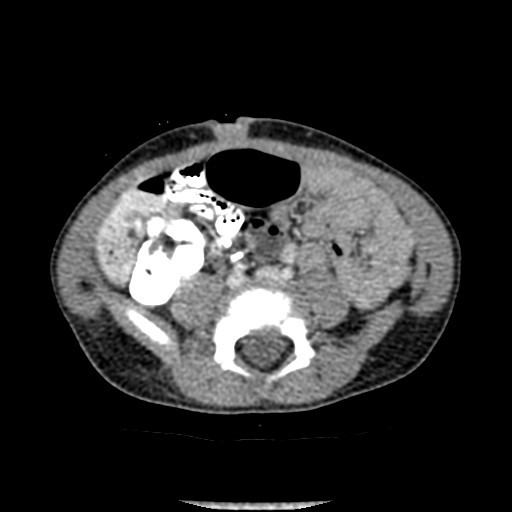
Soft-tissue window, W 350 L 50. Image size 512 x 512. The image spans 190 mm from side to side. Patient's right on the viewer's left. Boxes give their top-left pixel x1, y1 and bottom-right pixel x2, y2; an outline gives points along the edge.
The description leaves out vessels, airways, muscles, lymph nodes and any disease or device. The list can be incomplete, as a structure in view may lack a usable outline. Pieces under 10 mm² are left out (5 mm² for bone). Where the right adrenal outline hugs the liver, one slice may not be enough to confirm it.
Axial CT, male under 2 years old, IV and oral contrast given.
Outlined structures:
- Large intestine: outline [151, 173, 160, 174, 164, 179, 165, 205, 144, 218, 143, 236, 135, 252, 129, 279, 124, 287, 117, 287, 104, 277, 96, 263, 93, 252, 96, 237, 103, 221, 122, 193, 133, 183]; outline [237, 146, 261, 148, 300, 161, 303, 175, 297, 195, 273, 207, 252, 209, 232, 203, 214, 193, 206, 183, 204, 161, 213, 152]; x1=279 y1=242 x2=296 y2=263
- Small intestine: outline [196, 160, 202, 162, 203, 181, 211, 194, 232, 206, 256, 213, 275, 210, 298, 198, 304, 190, 308, 162, 332, 164, 373, 180, 394, 203, 410, 231, 413, 253, 407, 283, 391, 292, 378, 307, 356, 307, 331, 271, 300, 268, 297, 265, 299, 244, 285, 239, 270, 263, 245, 258, 222, 266, 202, 265, 186, 275, 161, 304, 140, 303, 128, 289, 138, 251, 147, 235, 146, 220, 167, 207, 168, 176]
- Skeleton: outline [252, 290, 263, 290, 274, 296, 280, 295, 287, 301, 286, 315, 302, 321, 305, 329, 304, 338, 313, 351, 306, 366, 282, 373, 285, 367, 296, 358, 296, 346, 294, 340, 273, 322, 265, 322, 251, 328, 235, 341, 232, 361, 242, 370, 241, 372, 224, 369, 214, 359, 216, 352, 214, 335, 218, 323, 229, 315, 233, 300]
- Outer skin contour: outline [248, 117, 297, 122, 364, 149, 417, 183, 448, 218, 457, 237, 462, 260, 457, 299, 432, 351, 401, 379, 308, 411, 271, 415, 197, 413, 157, 405, 124, 393, 100, 375, 76, 341, 54, 295, 50, 260, 56, 237, 78, 201, 122, 157, 166, 130, 202, 121]